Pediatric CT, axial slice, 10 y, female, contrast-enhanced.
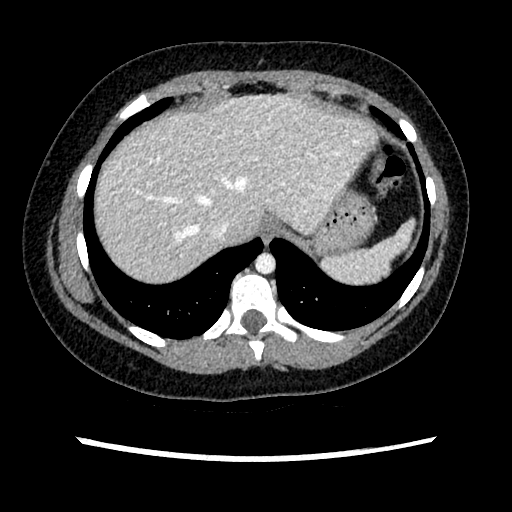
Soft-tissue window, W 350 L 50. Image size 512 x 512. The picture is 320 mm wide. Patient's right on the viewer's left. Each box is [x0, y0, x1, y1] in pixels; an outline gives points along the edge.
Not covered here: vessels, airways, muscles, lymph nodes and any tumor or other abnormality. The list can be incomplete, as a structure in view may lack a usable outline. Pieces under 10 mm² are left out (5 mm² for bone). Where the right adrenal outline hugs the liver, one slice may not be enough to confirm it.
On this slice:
Spinal canal: [241, 309, 266, 332]. Right lung: outline 96,171 91,196 95,236 109,261 134,282 147,286 173,284 223,250 260,240 261,250 234,275 219,316 202,333 179,339 151,331 125,317 102,292 90,264 84,236 84,199; outline 164,99 167,99 168,103 158,113 148,119 144,119 133,126 109,150 109,152 103,158 101,158 107,144 114,135 114,133 129,118 155,104 159,100. Left lung: outline 426,214 427,245 421,262 401,294 374,319 348,329 319,329 294,318 280,300 276,258 270,249 273,240 284,240 294,246 334,282 366,288 387,280 412,257 424,229; outline 375,109 391,119 398,126 401,135 393,131 373,111. Esophagus: [260, 214, 281, 245]. Liver at outline 260,93 291,94 332,112 370,120 378,130 376,144 318,227 305,234 266,210 253,238 223,247 172,281 149,283 123,271 102,244 94,219 96,183 105,160 114,148 134,129 172,108 194,110 235,96. Spleen: outline 412,216 416,219 416,225 411,240 406,250 393,260 389,274 384,279 372,284 349,284 333,278 320,266 320,260 326,255 341,253 354,248 374,246 394,235 400,226. The stomach is at outline 347,188 362,193 375,209 375,225 371,237 362,246 319,256 312,250 312,234 320,227. Large intestine at [366, 144, 407, 200]. Bones at [76, 233, 87, 268]; [77, 165, 91, 196]; outline 142,95 145,97 148,105 125,118 121,117 121,113 132,102; outline 131,327 141,328 155,334 164,341 164,344 162,346 155,346 146,343 132,333 130,330; outline 247,275 259,276 268,283 275,304 275,320 295,334 296,338 294,341 286,339 273,330 261,332 260,330 267,323 267,318 261,311 255,308 247,309 240,317 240,324 245,329 245,333 227,333 228,329 225,328 216,337 204,339 204,334 216,323 225,310 230,315 227,326 229,327 232,324 234,320 232,311 233,286 241,277; [249, 341, 264, 359]; outline 281,307 297,323 309,328 337,334 342,336 341,339 333,342 323,342 310,337 297,326 279,320 278,310; [400, 120, 416, 141]; outline 420,269 423,270 423,275 417,289 411,297 403,305 400,306 400,299 403,293; [426, 177, 435, 203]. Skin surface at outline 287,40 346,44 389,60 422,90 447,128 465,171 469,216 461,263 443,313 429,334 391,367 352,385 317,395 240,401 167,399 139,393 101,376 75,357 54,334 40,313 26,280 22,256 24,214 32,186 50,146 83,98 106,75 138,56 194,42.